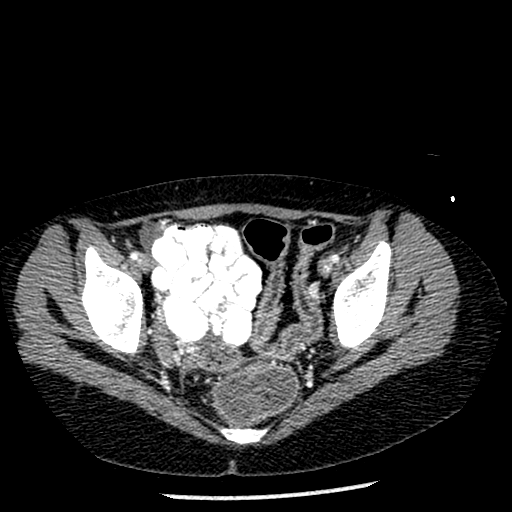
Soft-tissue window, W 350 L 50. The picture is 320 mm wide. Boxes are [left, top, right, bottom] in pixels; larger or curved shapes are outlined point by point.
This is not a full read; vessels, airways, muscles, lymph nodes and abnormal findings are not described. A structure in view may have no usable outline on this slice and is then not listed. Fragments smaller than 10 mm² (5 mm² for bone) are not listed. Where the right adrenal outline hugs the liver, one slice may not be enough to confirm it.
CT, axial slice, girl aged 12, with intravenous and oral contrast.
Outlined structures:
| Organ or tissue | Where |
|---|---|
| Small bowel | outline 174,223 214,223 236,228 247,254 261,268 262,288 255,300 251,334 242,344 225,341 221,335 215,337 209,330 198,341 187,342 167,326 162,294 150,281 150,274 158,264 151,249 165,229; area 42.0 cm² |
| Large bowel | [196, 343, 244, 374]; outline 253,216 279,220 290,231 283,265 285,283 280,318 269,339 271,344 281,329 299,323 293,305 292,269 299,254 300,230 323,221 330,221 335,226 333,241 311,260 307,273 308,290 321,311 324,335 293,361 258,355 248,345 254,312 268,277 268,268 250,252 242,235 245,220; area 34.8 cm² |
| Rectum | outline 255,362 273,363 292,370 297,378 297,393 293,403 283,411 249,425 239,425 215,408 211,390 224,376; area 16.1 cm² |
| Gonad | [152, 317, 175, 364]; area 3.0 cm² |
| Bone | outline 89,247 97,252 106,265 127,274 138,286 142,299 142,316 138,345 133,352 118,350 107,344 99,338 89,321 82,303 86,279 85,254; [222, 429, 265, 443]; outline 381,241 385,242 390,249 386,301 382,318 368,337 356,346 349,347 344,345 338,337 333,309 334,296 342,281 369,259 |
| Body surface (skin) | outline 227,174 294,174 381,190 401,199 454,234 477,254 497,283 504,302 503,318 479,379 450,417 398,445 357,461 310,473 257,478 176,477 128,469 99,457 64,424 32,379 14,339 1,297 1,246 88,200 159,182 |